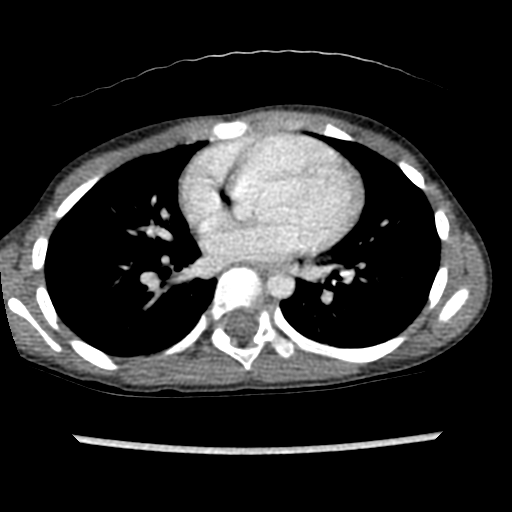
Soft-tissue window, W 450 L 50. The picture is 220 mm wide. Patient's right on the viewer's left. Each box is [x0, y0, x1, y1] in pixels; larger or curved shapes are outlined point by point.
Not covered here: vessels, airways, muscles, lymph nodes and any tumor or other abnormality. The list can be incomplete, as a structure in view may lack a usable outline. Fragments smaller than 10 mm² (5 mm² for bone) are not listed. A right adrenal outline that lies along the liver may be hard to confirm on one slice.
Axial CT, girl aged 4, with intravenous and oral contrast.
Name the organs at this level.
Right lung, heart, spinal canal, esophagus and left lung.
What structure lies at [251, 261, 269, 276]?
Esophagus.
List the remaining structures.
- Right lung: outline 181,146 195,147 177,178 176,202 197,254 187,263 180,264 163,253 157,263 142,269 137,278 150,295 150,304 174,286 194,280 213,283 211,298 192,327 177,340 129,354 105,351 70,327 52,301 46,279 46,256 52,235 63,218 102,180 134,160 with a hole 163,206 170,214 169,229 175,238 172,243 151,240 139,232 131,232 150,217 158,219 159,209; 39.6 cm²
- Heart: outline 278,133 316,140 351,166 362,188 357,215 337,239 304,256 225,259 211,254 194,237 182,208 180,186 189,164 197,154 214,144; 34.6 cm²
- Spinal canal: [225, 311, 257, 341]
- Left lung: outline 332,140 361,145 395,165 424,195 439,240 437,269 420,310 396,334 370,345 342,346 309,337 287,320 281,307 282,302 304,283 319,286 319,300 328,306 334,300 336,287 353,283 366,267 362,261 352,262 349,239 366,203 364,178 331,143; 29.8 cm²
- Bones: outline 11,298 15,298 21,302 37,324 60,347 59,351 53,349 37,329 24,317 10,309 8,301; [32, 237, 47, 269]; [36, 287, 57, 328]; outline 95,177 97,177 95,182 65,213 57,217 55,213 63,201 77,188; outline 74,340 83,342 100,351 116,367 114,369 106,369 88,361 74,349 71,343; outline 203,316 205,317 205,327 198,336 186,347 172,353 166,353 168,350 182,341 196,327; [212, 267, 260, 319]; outline 264,311 268,314 271,328 275,333 275,338 277,340 282,339 291,343 293,350 292,353 285,357 277,351 274,345 276,343 275,341 267,340 263,343 257,355 251,361 250,367 246,369 238,359 217,347 212,340 212,336 215,330 220,328 229,338 230,344 235,348 243,350 255,348 258,345 254,342 253,338 259,327 259,318; [215, 122, 245, 139]; outline 276,308 279,309 283,318 296,332 304,338 324,346 337,349 361,349 376,346 395,338 402,337 403,340 390,352 374,360 366,362 352,362 343,360 330,355 301,348 275,322 274,313; [324, 124, 350, 139]; [400, 162, 424, 188]; [429, 267, 447, 307]; [435, 210, 449, 239]; [439, 289, 467, 321]
- Skin surface: outline 280,104 325,106 370,118 406,139 436,171 477,230 491,269 491,292 485,310 462,339 421,364 342,385 295,391 246,390 211,396 129,392 52,371 22,353 1,305 4,301 0,282 1,234 30,211 68,163 103,142 151,124